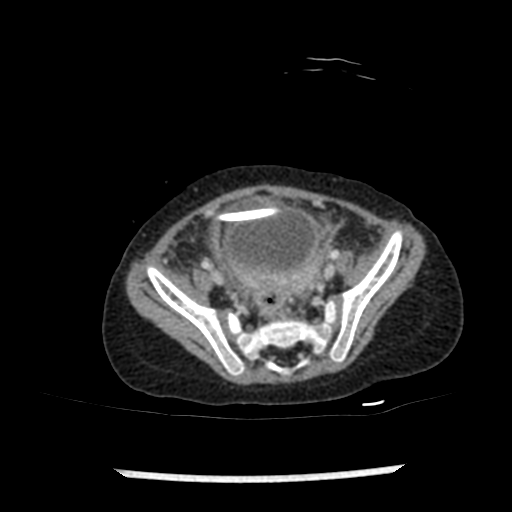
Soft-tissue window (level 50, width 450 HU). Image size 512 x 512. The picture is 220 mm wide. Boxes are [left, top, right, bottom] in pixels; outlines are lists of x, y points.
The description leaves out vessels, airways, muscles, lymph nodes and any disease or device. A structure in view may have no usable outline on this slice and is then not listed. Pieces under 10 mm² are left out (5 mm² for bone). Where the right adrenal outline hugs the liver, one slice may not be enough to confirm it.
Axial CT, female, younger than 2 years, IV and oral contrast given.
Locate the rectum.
Outline 257,283 279,284 287,296 286,302 275,311 263,313 252,299 253,290.
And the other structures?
Bladder: outline 259,202 287,203 308,213 316,222 318,241 315,252 304,271 294,279 283,282 253,281 238,276 228,263 223,246 226,222 238,210
Bone: outline 150,267 155,268 191,300 201,306 214,310 228,346 242,363 243,369 241,372 234,374 228,371 199,328 161,297 148,275 148,268; [230, 314, 239, 332]; outline 330,302 335,306 335,322 323,355 314,353 314,347 310,342 299,340 290,346 281,346 274,343 263,345 258,352 259,357 251,361 244,355 238,345 237,341 241,334 252,335 256,329 259,330 274,322 298,320 304,321 309,325 321,324 325,319 326,305; [268, 362, 281, 371]; [290, 354, 311, 371]; outline 396,232 400,233 401,242 394,268 363,309 345,357 340,361 332,360 328,352 338,338 342,327 343,294 357,285 366,276 382,254 392,235
Body surface (skin): outline 248,166 279,166 332,174 363,183 402,205 435,237 455,274 462,311 459,330 450,349 424,369 385,377 349,393 308,401 209,403 174,395 156,395 127,383 115,369 106,349 104,315 110,285 132,241 148,220 193,183 220,170